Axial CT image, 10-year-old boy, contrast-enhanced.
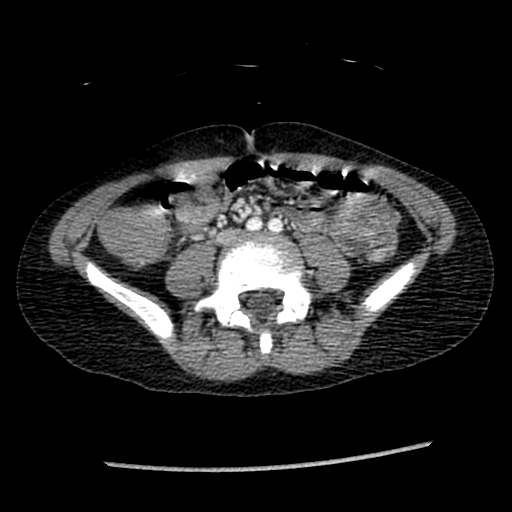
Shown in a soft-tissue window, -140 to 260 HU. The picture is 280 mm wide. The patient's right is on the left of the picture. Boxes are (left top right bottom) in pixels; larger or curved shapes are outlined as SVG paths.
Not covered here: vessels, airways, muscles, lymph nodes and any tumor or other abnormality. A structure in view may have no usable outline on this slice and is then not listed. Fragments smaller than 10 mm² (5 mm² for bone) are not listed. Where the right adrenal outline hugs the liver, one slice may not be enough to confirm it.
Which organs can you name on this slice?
Small intestine and large intestine.
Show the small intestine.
Outline M247 153L306 168L360 174L385 191L399 210L400 223L396 229L375 234L363 247L361 257L354 259L346 255L332 238L318 232L295 229L276 194L250 191L238 194L230 202L203 239L180 240L159 205L163 185L175 177L193 178L217 172Z.
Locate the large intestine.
Outline M128 205H145L156 209L165 217L171 231L163 255L143 267L133 268L117 259L102 245L97 234L98 220L105 212L117 206Z; (364 232 399 264).
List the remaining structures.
- Skeleton: outline M89 264L94 266L113 282L157 305L167 315L171 323L170 335L162 337L155 333L129 306L99 286L95 285L88 277L87 266Z; outline M248 250H275L294 264L298 272V281L310 296L307 311L302 318L279 322L277 316L284 309L282 302L285 293L270 286L247 289L237 295L238 309L249 319L247 326L230 325L228 321L222 323L218 319L216 308L203 303L219 288L220 275L226 263L239 252Z; (260 333 271 353); outline M409 264L412 266L413 271L401 289L381 306L374 309L369 307L367 300L370 295L381 284L400 270L402 267Z
- Outer skin contour: outline M273 122L311 124L361 142L439 176L466 197L489 241L493 286L482 319L463 341L415 365L324 389L285 395L224 397L154 391L86 371L68 362L32 331L18 304L16 277L26 237L47 206L119 160L179 132L213 124L252 128Z